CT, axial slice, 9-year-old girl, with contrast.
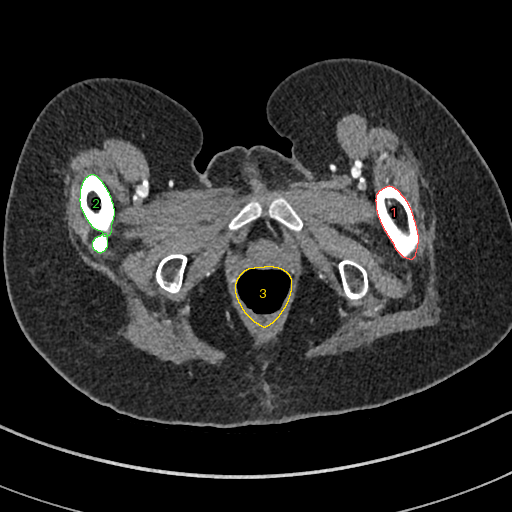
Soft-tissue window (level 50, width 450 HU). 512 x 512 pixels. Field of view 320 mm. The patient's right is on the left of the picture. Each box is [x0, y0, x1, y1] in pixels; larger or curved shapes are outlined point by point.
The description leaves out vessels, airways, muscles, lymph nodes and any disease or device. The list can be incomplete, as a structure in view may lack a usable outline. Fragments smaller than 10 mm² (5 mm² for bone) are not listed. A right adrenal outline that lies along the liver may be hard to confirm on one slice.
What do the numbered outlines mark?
1: left proximal femur
2: right proximal femur
3: rectum
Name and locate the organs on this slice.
Rectum: outline 264,266 281,268 291,278 291,291 285,307 279,316 265,327 254,322 244,312 235,293 236,280 244,270; 10.3 cm²
Right proximal femur: [79, 174, 114, 253]; 6.9 cm²
Left proximal femur: [375, 185, 418, 259]; 8.1 cm²
Other bones: [156, 254, 187, 292]; outline 251,203 257,203 259,205 261,209 261,214 239,227 234,229 230,228 229,225 233,219 247,205; outline 279,199 284,200 297,215 302,224 300,229 292,229 270,214 270,207 272,203; [338, 260, 367, 299]
Skin surface: outline 333,58 372,60 415,80 446,108 484,159 510,208 510,333 467,368 404,399 372,409 259,427 220,429 134,419 104,407 71,385 24,335 1,273 1,223 14,171 24,142 44,107 76,82 96,77 123,78 155,88 193,116 201,130 200,157 203,161 234,147 281,149 285,142 267,115 271,94 300,68